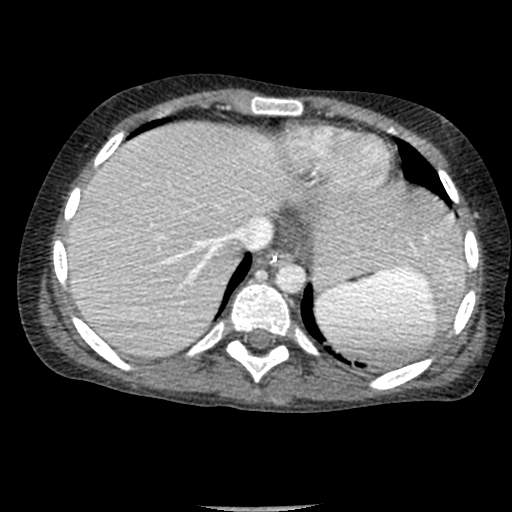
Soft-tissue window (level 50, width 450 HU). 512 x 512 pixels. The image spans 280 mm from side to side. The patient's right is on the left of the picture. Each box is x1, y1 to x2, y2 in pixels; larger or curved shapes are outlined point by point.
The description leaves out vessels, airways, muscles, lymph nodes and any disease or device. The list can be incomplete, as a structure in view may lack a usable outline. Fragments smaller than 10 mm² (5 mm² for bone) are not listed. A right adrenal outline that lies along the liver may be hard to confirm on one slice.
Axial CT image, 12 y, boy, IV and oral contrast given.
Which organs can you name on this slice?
Liver, right lung, spinal canal, esophagus, heart, left lung and stomach.
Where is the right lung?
Outline [246, 255, 249, 255, 251, 258, 249, 268, 243, 278, 232, 291, 228, 295, 226, 295, 228, 284]; about 1.2 cm² on this slice.
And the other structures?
Liver: outline [186, 121, 224, 123, 270, 133, 280, 145, 289, 175, 289, 188, 276, 222, 238, 261, 205, 333, 173, 354, 158, 358, 137, 357, 108, 343, 78, 308, 67, 275, 67, 239, 90, 184, 120, 147, 148, 130]; outline [393, 175, 410, 180, 441, 200, 459, 227, 464, 254, 464, 285, 455, 320, 443, 341, 440, 341, 440, 312, 434, 284, 428, 273, 416, 265, 382, 265, 355, 279, 340, 280, 315, 294, 313, 292, 311, 263, 321, 205, 337, 194, 357, 197, 373, 194, 381, 190]; about 152.0 cm² on this slice
Spinal canal: outline [258, 329, 263, 329, 269, 334, 269, 341, 262, 348, 254, 347, 249, 341, 250, 333]
Esophagus: x1=268 y1=254 x2=279 y2=265
Heart: outline [307, 121, 338, 124, 378, 134, 385, 143, 388, 155, 388, 168, 382, 184, 369, 192, 352, 193, 299, 176, 286, 159, 285, 129, 289, 123]; about 18.1 cm² on this slice
Left lung: outline [308, 287, 311, 289, 312, 294, 311, 310, 313, 318, 322, 336, 320, 340, 316, 339, 309, 333, 302, 320, 300, 305, 304, 295, 304, 291]; outline [398, 140, 402, 140, 413, 147, 435, 170, 447, 195, 447, 200, 443, 199, 428, 188, 412, 182, 405, 177, 401, 166, 402, 160, 398, 150]; about 5.6 cm² on this slice
Stomach: outline [392, 266, 414, 268, 429, 280, 437, 314, 431, 343, 417, 357, 390, 365, 364, 363, 342, 355, 331, 345, 317, 323, 314, 312, 316, 298, 336, 285, 355, 282]; about 28.3 cm² on this slice
Skeleton: outline [57, 241, 59, 241, 62, 244, 65, 250, 66, 277, 63, 283, 58, 279, 56, 275, 53, 262, 53, 250, 54, 245]; x1=64 y1=188 x2=80 y2=219; outline [74, 318, 81, 320, 105, 342, 113, 352, 124, 363, 129, 366, 129, 368, 123, 369, 118, 367, 100, 355, 80, 335, 74, 324]; outline [119, 133, 122, 134, 122, 137, 117, 147, 107, 158, 96, 165, 94, 160, 102, 148, 111, 138]; outline [221, 322, 223, 323, 221, 337, 211, 346, 197, 353, 190, 354, 189, 352, 192, 348]; outline [233, 341, 238, 341, 244, 347, 247, 353, 253, 357, 266, 357, 272, 350, 279, 346, 285, 347, 288, 356, 286, 359, 273, 365, 256, 381, 248, 369, 227, 351, 228, 345]; outline [253, 284, 262, 285, 278, 293, 283, 299, 287, 307, 289, 319, 289, 325, 283, 335, 273, 333, 269, 327, 253, 326, 250, 330, 246, 330, 236, 329, 234, 326, 232, 310, 237, 295, 244, 288]; outline [255, 97, 298, 101, 301, 104, 301, 112, 295, 115, 256, 113, 252, 110, 251, 107, 252, 100]; x1=295 y1=328 x2=317 y2=354; outline [425, 360, 430, 361, 427, 367, 420, 373, 403, 383, 385, 389, 378, 389, 371, 385, 378, 378, 388, 372]; x1=439 y1=170 x2=458 y2=202; outline [471, 291, 473, 292, 475, 297, 473, 308, 465, 325, 458, 333, 456, 333, 454, 323, 456, 320, 458, 310, 465, 296]; outline [469, 231, 473, 234, 475, 238, 478, 252, 478, 262, 474, 268, 470, 266, 465, 256, 464, 242, 466, 234]
Outer skin contour: outline [196, 73, 227, 74, 300, 88, 355, 90, 395, 96, 439, 113, 466, 136, 493, 180, 510, 220, 511, 240, 510, 285, 501, 325, 485, 368, 470, 392, 449, 401, 388, 403, 315, 413, 250, 411, 189, 405, 117, 391, 61, 375, 38, 357, 20, 319, 18, 258, 28, 216, 54, 159, 77, 126, 109, 97, 153, 80]